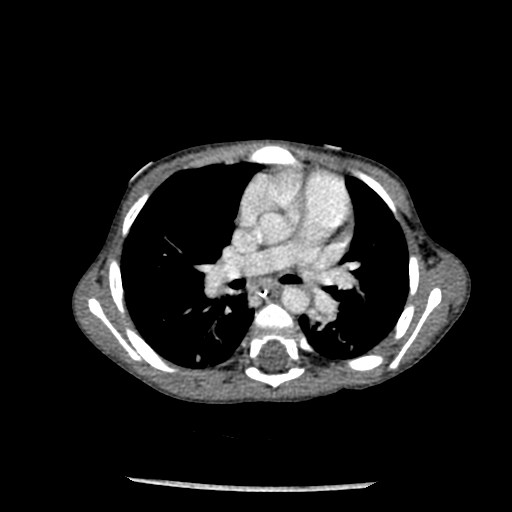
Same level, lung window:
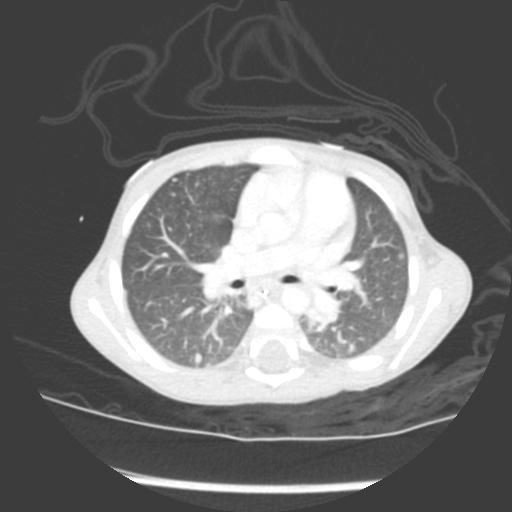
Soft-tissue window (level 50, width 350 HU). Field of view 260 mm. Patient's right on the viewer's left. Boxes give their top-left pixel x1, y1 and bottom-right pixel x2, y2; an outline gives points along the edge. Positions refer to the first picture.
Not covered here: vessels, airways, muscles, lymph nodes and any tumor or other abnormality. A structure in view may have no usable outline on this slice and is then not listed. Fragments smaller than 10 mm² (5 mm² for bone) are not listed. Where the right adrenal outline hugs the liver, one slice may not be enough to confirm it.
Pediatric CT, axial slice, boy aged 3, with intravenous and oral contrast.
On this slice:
Right lung: outline [240, 161, 260, 164, 262, 168, 241, 195, 230, 242, 214, 263, 196, 267, 204, 275, 204, 292, 209, 298, 234, 294, 236, 291, 230, 283, 243, 278, 247, 302, 254, 312, 253, 320, 229, 359, 211, 368, 182, 367, 159, 355, 140, 335, 128, 313, 119, 263, 122, 243, 151, 193, 174, 172]; 51.0 cm². The heart is at outline [284, 165, 325, 168, 339, 174, 345, 183, 353, 213, 353, 230, 346, 251, 330, 268, 259, 273, 241, 259, 234, 247, 236, 215, 249, 182, 261, 170]; 28.7 cm². Esophagus: x1=251 y1=278 x2=280 y2=301; 1.4 cm². The spinal canal is at x1=259 y1=342 x2=288 y2=371. Left lung at x1=291 y1=276 x2=298 y2=282; outline [347, 176, 368, 186, 398, 222, 407, 245, 409, 288, 395, 324, 380, 341, 355, 357, 329, 359, 308, 342, 298, 320, 304, 315, 309, 325, 315, 326, 319, 332, 336, 319, 340, 303, 326, 290, 329, 286, 339, 290, 354, 289, 363, 298, 365, 295, 353, 273, 361, 263, 342, 261, 350, 249, 356, 224, 354, 206, 346, 187]; 25.2 cm². Bones at outline [92, 298, 99, 304, 105, 318, 112, 327, 138, 356, 139, 354, 130, 341, 128, 332, 132, 332, 140, 338, 151, 349, 158, 359, 170, 370, 163, 370, 154, 367, 141, 356, 139, 357, 139, 359, 134, 359, 102, 319, 90, 310, 89, 300]; x1=109 y1=263 x2=122 y2=310; outline [144, 196, 147, 197, 145, 201, 126, 231, 124, 232, 123, 226, 127, 214, 132, 207]; outline [252, 367, 255, 368, 261, 374, 267, 376, 287, 374, 291, 369, 294, 368, 303, 371, 298, 376, 289, 380, 282, 381, 277, 385, 273, 386, 267, 382, 250, 377, 246, 373, 246, 371]; outline [266, 336, 278, 336, 285, 340, 292, 339, 295, 343, 297, 357, 291, 357, 287, 351, 286, 346, 279, 339, 274, 337, 269, 338, 263, 343, 260, 346, 258, 352, 254, 356, 252, 356, 250, 354, 252, 341, 255, 339, 261, 340]; x1=252 y1=146 x2=294 y2=163; x1=256 y1=304 x2=291 y2=327; x1=302 y1=340 x2=307 y2=348; x1=352 y1=355 x2=381 y2=370; outline [360, 174, 371, 178, 381, 186, 393, 202, 393, 209, 373, 188, 363, 180]; outline [435, 288, 438, 288, 440, 291, 441, 298, 439, 302, 426, 316, 415, 337, 399, 359, 396, 366, 391, 367, 391, 364, 398, 356, 402, 348, 416, 329, 420, 319, 426, 310, 430, 293]; x1=397 y1=307 x2=413 y2=337; x1=409 y1=258 x2=418 y2=293. Skin surface at outline [253, 139, 335, 146, 385, 166, 406, 187, 429, 234, 463, 264, 469, 278, 465, 307, 439, 342, 415, 364, 376, 385, 304, 401, 198, 403, 171, 397, 147, 385, 105, 356, 82, 332, 73, 312, 74, 291, 102, 247, 124, 192, 135, 174, 151, 162, 187, 148].